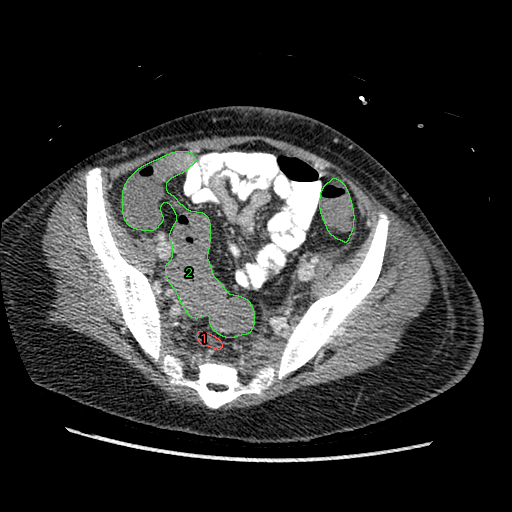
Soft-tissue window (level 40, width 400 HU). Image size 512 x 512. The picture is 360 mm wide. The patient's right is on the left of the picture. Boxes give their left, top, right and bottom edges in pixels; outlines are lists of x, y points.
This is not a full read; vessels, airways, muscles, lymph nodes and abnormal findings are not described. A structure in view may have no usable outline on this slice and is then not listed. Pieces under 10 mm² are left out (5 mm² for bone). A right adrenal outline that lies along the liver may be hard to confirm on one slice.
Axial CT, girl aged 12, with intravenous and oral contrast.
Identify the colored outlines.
1: rectum
2: large intestine
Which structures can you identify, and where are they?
Large intestine: outline (175, 151) (188, 151) (196, 160) (185, 171) (172, 177) (166, 183) (166, 189) (187, 209) (202, 212) (208, 217) (210, 241) (207, 258) (213, 275) (230, 294) (247, 299) (254, 311) (253, 327) (246, 334) (222, 336) (212, 329) (207, 315) (191, 317) (181, 304) (165, 275) (165, 265) (172, 256) (169, 233) (176, 220) (168, 203) (161, 205) (163, 220) (153, 230) (133, 228) (124, 220) (122, 190) (127, 179) (141, 166); left=319, top=178, right=354, bottom=242
Small intestine: outline (218, 152) (294, 156) (312, 164) (321, 173) (319, 194) (305, 241) (289, 253) (283, 269) (256, 291) (239, 286) (233, 275) (256, 255) (253, 244) (216, 204) (209, 201) (194, 204) (184, 193) (184, 183) (192, 166) (203, 156)
Rectum: left=196, top=331, right=222, bottom=349
Bones: outline (96, 168) (100, 171) (108, 227) (119, 254) (145, 276) (152, 290) (159, 314) (160, 345) (157, 359) (140, 345) (126, 325) (111, 280) (88, 235) (86, 177); outline (166, 356) (172, 357) (178, 363) (188, 378) (187, 381) (196, 383) (200, 378) (199, 367) (209, 363) (233, 368) (236, 371) (236, 381) (243, 387) (248, 386) (251, 379) (260, 370) (271, 368) (273, 370) (272, 384) (267, 389) (261, 389) (259, 393) (243, 393) (215, 408) (210, 407) (194, 388) (185, 384) (176, 383) (175, 378) (165, 371) (164, 358) with a hole (211, 379) (224, 379) (229, 384) (228, 389) (223, 393) (210, 392) (206, 386); outline (381, 214) (388, 222) (387, 235) (382, 264) (374, 285) (337, 326) (337, 332) (332, 334) (312, 357) (280, 378) (278, 373) (282, 356) (296, 326) (313, 303) (341, 289) (359, 269)
Skin surface: outline (226, 106) (275, 108) (322, 122) (365, 150) (410, 195) (468, 279) (481, 306) (483, 334) (479, 352) (468, 372) (454, 386) (418, 407) (357, 431) (303, 443) (251, 444) (226, 439) (207, 440) (129, 423) (50, 393) (34, 381) (16, 344) (1, 294) (1, 224) (37, 192) (92, 154) (175, 118)